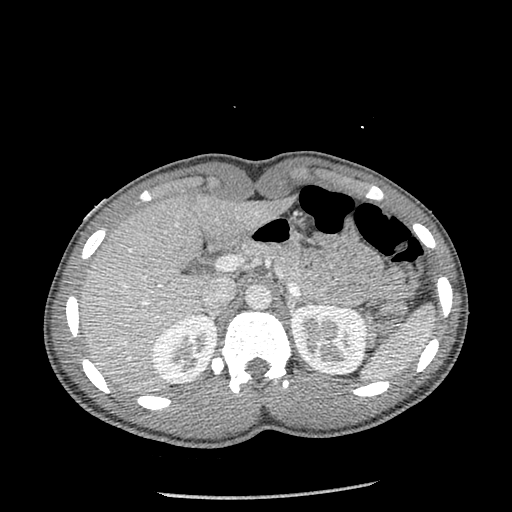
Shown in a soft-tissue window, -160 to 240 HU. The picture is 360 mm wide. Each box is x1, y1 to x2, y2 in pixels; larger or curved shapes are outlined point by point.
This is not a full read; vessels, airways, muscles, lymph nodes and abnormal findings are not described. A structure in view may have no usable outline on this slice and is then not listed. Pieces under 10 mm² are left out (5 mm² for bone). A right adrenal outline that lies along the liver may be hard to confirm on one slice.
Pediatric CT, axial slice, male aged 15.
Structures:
Spinal canal: x1=245 y1=359 x2=267 y2=375. The liver is at outline [184, 193, 230, 202, 265, 201, 291, 195, 295, 198, 285, 209, 238, 237, 206, 240, 200, 251, 181, 266, 181, 273, 185, 276, 209, 277, 199, 292, 201, 310, 167, 324, 151, 341, 149, 357, 152, 370, 169, 389, 154, 393, 131, 391, 108, 379, 88, 350, 80, 317, 83, 283, 97, 251, 122, 222, 154, 202]. Gallbladder: x1=184 y1=261 x2=211 y2=276. The spleen is at outline [428, 302, 432, 303, 435, 311, 434, 326, 427, 342, 417, 355, 402, 369, 388, 377, 376, 380, 362, 379, 359, 373, 369, 358, 414, 310]. Stomach: x1=292 y1=221 x2=305 y2=239. Pancreas: outline [242, 244, 290, 247, 299, 260, 302, 270, 301, 280, 298, 282, 287, 280, 275, 262, 266, 255, 258, 253, 247, 258, 239, 249, 239, 246]; x1=366 y1=316 x2=377 y2=349. Duodenum at x1=206 y1=240 x2=233 y2=253; x1=247 y1=216 x2=291 y2=244. Small intestine at outline [350, 242, 357, 242, 370, 249, 384, 266, 397, 268, 410, 278, 418, 279, 417, 291, 407, 307, 381, 309, 368, 302, 341, 305, 313, 301, 303, 294, 301, 282, 305, 272, 302, 248, 333, 250]. Large intestine at outline [310, 183, 379, 206, 403, 221, 418, 237, 424, 249, 418, 273, 411, 276, 403, 268, 390, 265, 371, 246, 353, 238, 334, 247, 317, 243, 312, 237, 308, 219, 297, 204, 300, 187]; x1=378 y1=310 x2=405 y2=340. Left adrenal gland at outline [286, 292, 294, 296, 305, 298, 306, 301, 304, 303, 296, 302, 293, 306, 292, 312, 290, 313, 285, 300]. The right kidney is at outline [194, 315, 205, 315, 214, 323, 217, 338, 213, 352, 203, 371, 194, 380, 183, 384, 170, 383, 160, 377, 154, 367, 152, 360, 154, 342, 165, 329]. The left kidney is at outline [309, 305, 340, 306, 353, 310, 363, 317, 366, 328, 365, 353, 353, 371, 341, 375, 324, 373, 313, 368, 302, 358, 294, 341, 291, 320, 298, 308]. Bones: x1=66 y1=297 x2=78 y2=334; outline [99, 230, 102, 230, 104, 233, 103, 239, 88, 257, 84, 257, 82, 255, 82, 251, 86, 241, 92, 234]; outline [85, 360, 91, 362, 102, 375, 108, 389, 107, 392, 98, 388, 87, 376, 82, 364]; x1=138 y1=396 x2=169 y2=409; x1=141 y1=192 x2=149 y2=199; outline [245, 312, 263, 312, 272, 315, 281, 324, 287, 337, 289, 356, 285, 362, 285, 372, 275, 378, 266, 376, 270, 364, 265, 359, 256, 356, 248, 360, 244, 370, 249, 375, 249, 379, 242, 383, 235, 393, 230, 388, 231, 376, 226, 364, 216, 373, 212, 368, 212, 361, 215, 358, 223, 358, 222, 349, 228, 326, 237, 315]; x1=354 y1=381 x2=388 y2=396; x1=367 y1=186 x2=382 y2=199; outline [415, 224, 420, 224, 429, 231, 435, 242, 435, 244, 432, 247, 427, 246, 420, 239, 414, 230]; outline [432, 340, 435, 340, 437, 342, 437, 351, 430, 362, 422, 370, 419, 371, 417, 367, 420, 355]; x1=437 y1=278 x2=451 y2=314. Skin surface: outline [300, 150, 337, 156, 381, 174, 415, 197, 446, 231, 463, 272, 468, 311, 461, 349, 443, 380, 413, 406, 369, 429, 335, 437, 302, 437, 280, 431, 263, 431, 245, 441, 218, 449, 181, 447, 141, 437, 107, 423, 81, 407, 63, 387, 48, 359, 44, 342, 44, 311, 60, 260, 86, 215, 126, 184, 177, 160, 201, 154, 228, 154, 261, 160].